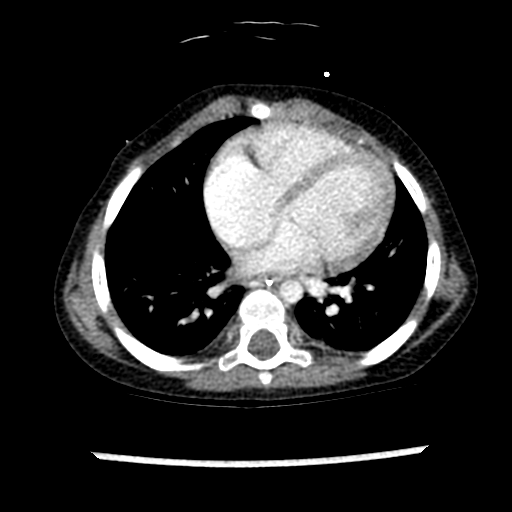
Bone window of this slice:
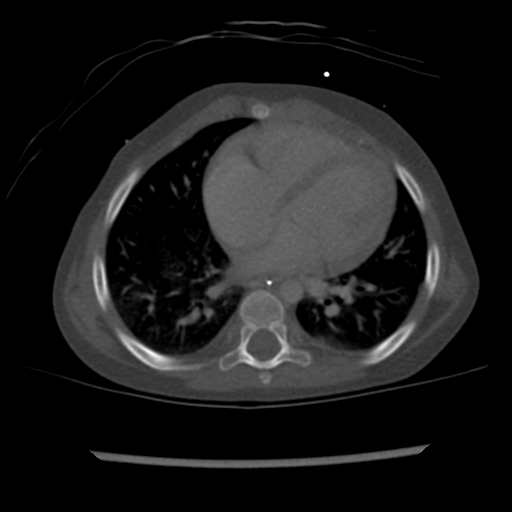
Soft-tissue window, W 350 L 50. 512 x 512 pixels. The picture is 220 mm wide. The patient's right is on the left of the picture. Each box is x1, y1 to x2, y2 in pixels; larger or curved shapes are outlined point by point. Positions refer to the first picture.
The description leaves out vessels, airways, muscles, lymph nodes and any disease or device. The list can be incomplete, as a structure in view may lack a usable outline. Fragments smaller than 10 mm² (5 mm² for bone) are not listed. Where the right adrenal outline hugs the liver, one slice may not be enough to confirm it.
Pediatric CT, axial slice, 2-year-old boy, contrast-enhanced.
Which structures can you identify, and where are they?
[{"structure": "vertebral canal", "location": ["x1=250 y1=330 x2=276 y2=356"]},
{"structure": "right lung", "location": ["outline [240, 117, 249, 118, 251, 122, 219, 145, 209, 158, 201, 183, 201, 200, 209, 229, 228, 261, 222, 267, 209, 266, 206, 275, 216, 274, 219, 278, 206, 288, 202, 298, 191, 303, 190, 311, 180, 317, 176, 325, 191, 324, 202, 315, 209, 319, 214, 314, 210, 303, 222, 296, 237, 291, 240, 297, 234, 311, 205, 344, 188, 352, 164, 352, 139, 339, 115, 305, 106, 270, 108, 234, 135, 185, 157, 161, 201, 129]"]},
{"structure": "left lung", "location": ["outline [306, 301, 310, 303, 312, 302, 315, 305, 311, 309, 311, 311, 314, 314, 315, 319, 317, 321, 320, 319, 321, 316, 325, 318, 325, 321, 330, 330, 328, 333, 312, 334, 303, 327, 296, 314, 296, 309, 301, 302]", "outline [400, 184, 418, 212, 425, 234, 423, 278, 400, 323, 372, 345, 358, 347, 336, 336, 340, 329, 333, 320, 343, 310, 348, 310, 357, 298, 385, 293, 381, 288, 378, 290, 374, 283, 359, 279, 354, 271, 381, 246, 387, 252, 386, 259, 401, 252, 405, 239, 403, 235, 385, 242, 396, 211]"]},
{"structure": "heart", "location": ["outline [276, 121, 302, 122, 331, 130, 371, 152, 391, 174, 394, 201, 385, 231, 367, 256, 343, 271, 311, 278, 261, 273, 232, 257, 210, 223, 204, 186, 215, 154, 236, 134]"]},
{"structure": "esophagus", "location": ["x1=261 y1=276 x2=279 y2=290"]},
{"structure": "bone", "location": ["x1=92 y1=253 x2=108 y2=311", "outline [136, 168, 139, 169, 139, 174, 136, 180, 131, 186, 112, 221, 109, 224, 105, 225, 104, 222, 106, 210, 110, 199, 119, 185]", "outline [116, 328, 120, 329, 124, 333, 151, 350, 164, 356, 175, 359, 180, 365, 200, 366, 197, 368, 180, 370, 159, 370, 153, 368, 142, 362, 128, 350, 118, 337]", "outline [262, 290, 268, 291, 279, 300, 283, 306, 282, 322, 286, 327, 287, 342, 294, 350, 308, 353, 310, 362, 303, 366, 296, 362, 283, 361, 268, 369, 260, 369, 240, 362, 228, 369, 221, 369, 219, 366, 220, 359, 233, 351, 240, 342, 240, 330, 244, 324, 240, 315, 242, 302, 251, 293] with a hole [260, 328, 271, 331, 280, 345, 278, 352, 264, 361, 258, 360, 247, 351, 247, 344, 251, 335]", "x1=253 y1=104 x2=269 y2=117", "x1=258 y1=372 x2=271 y2=383", "outline [411, 321, 415, 322, 413, 330, 392, 353, 375, 363, 362, 363, 362, 361, 367, 357, 369, 352, 391, 336, 402, 326]", "x1=395 y1=163 x2=425 y2=211", "x1=425 y1=243 x2=440 y2=296"]},
{"structure": "body surface (skin)", "location": ["outline [229, 83, 313, 86, 360, 100, 397, 123, 434, 167, 471, 252, 477, 290, 461, 326, 415, 373, 382, 385, 301, 399, 188, 399, 116, 383, 86, 364, 65, 338, 54, 308, 56, 273, 72, 229, 110, 164, 132, 138, 179, 102, 206, 88]"]}]